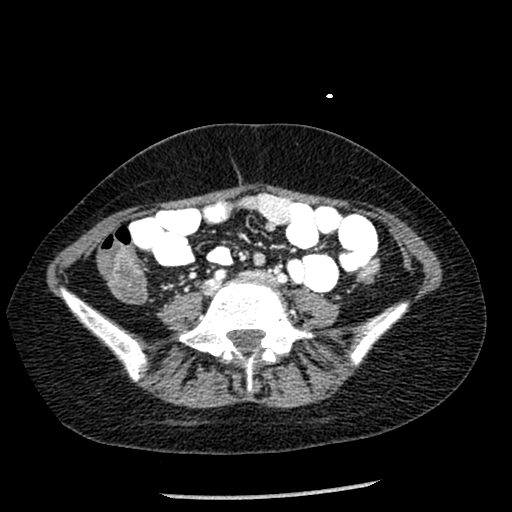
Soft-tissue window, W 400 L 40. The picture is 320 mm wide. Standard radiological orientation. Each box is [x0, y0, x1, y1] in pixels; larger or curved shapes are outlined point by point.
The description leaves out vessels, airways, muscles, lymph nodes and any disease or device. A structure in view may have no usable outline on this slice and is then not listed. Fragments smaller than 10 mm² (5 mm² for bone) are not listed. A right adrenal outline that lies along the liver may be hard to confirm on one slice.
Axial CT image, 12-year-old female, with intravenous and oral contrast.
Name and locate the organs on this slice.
- Small intestine: outline 255,193 284,196 313,208 327,205 343,216 360,214 375,227 377,251 359,269 352,272 343,269 330,291 317,292 295,283 286,265 289,259 301,259 308,253 340,254 342,248 336,230 321,232 314,246 301,249 288,240 286,225 270,232 265,228 266,220 261,215 238,208 229,219 218,224 202,220 199,227 186,236 195,257 193,263 161,265 152,252 134,243 129,226 131,221 151,217 159,210 204,206; [206, 245, 233, 265]; [253, 251, 266, 266]
- Large intestine: outline 121,224 125,224 129,228 135,257 145,277 147,298 141,304 127,304 118,300 98,272 96,264 98,245 110,231; [356, 256, 380, 282]
- Bones: outline 63,290 82,302 137,343 145,360 138,368 137,379 134,379 130,375 126,363 119,354 70,307 62,293; outline 231,282 268,287 277,296 291,326 311,336 296,338 287,352 275,352 274,361 263,359 266,349 261,346 261,340 265,332 257,328 234,329 226,333 238,352 232,350 230,359 225,359 222,352 215,356 180,340 182,334 193,330 201,322 200,318 207,313 215,295; [247, 357, 253, 389]; outline 403,304 405,304 404,310 373,340 359,361 356,363 351,355 363,338 367,335 365,332 369,331 369,323 374,318 386,313 388,314
- Skin surface: outline 224,123 301,124 339,134 396,169 453,226 477,270 485,303 486,330 479,355 468,375 430,412 389,433 360,441 287,453 220,457 156,453 92,441 69,428 50,407 24,363 8,317 10,297 33,253 46,235 93,188 127,160 179,132